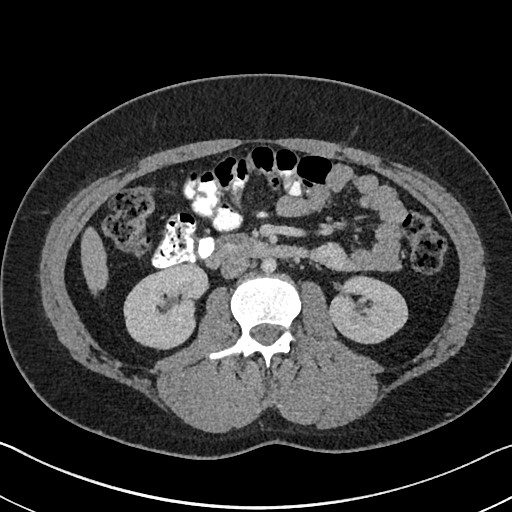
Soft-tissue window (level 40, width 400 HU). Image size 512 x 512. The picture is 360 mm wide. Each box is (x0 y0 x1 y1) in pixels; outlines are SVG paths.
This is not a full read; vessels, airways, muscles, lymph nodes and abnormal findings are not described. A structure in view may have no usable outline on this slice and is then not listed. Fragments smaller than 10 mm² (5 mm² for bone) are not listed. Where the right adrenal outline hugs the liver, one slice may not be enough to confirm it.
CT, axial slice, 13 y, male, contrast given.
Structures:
| Organ or tissue | Where |
|---|---|
| Liver | (80 226 108 296) |
| Large bowel | outline M131 186L153 187L158 190L154 198L155 210L147 217L146 226V230L152 236L153 248L150 253L141 258L117 248L110 238L104 236L101 229V221L108 213L107 200L118 190Z; (151 211 213 268); (164 179 178 195); (401 209 448 276) |
| Right kidney | outline M181 264L199 266L208 279L207 289L194 303L196 321L193 331L179 346L167 350L136 342L128 333L124 322L123 305L126 297L148 275Z |
| Small bowel | outline M260 145L274 149L287 147L300 157L306 154L324 156L334 163L346 164L356 175L373 173L379 185L393 186L406 208L399 223L403 236L399 241L398 259L403 268L345 273L311 259L310 251L325 242L339 244L347 255L355 248L370 250L377 242L374 232L382 217L377 211L360 207L362 194L350 179L340 192L333 191L329 195L317 213L306 217H282L276 213L275 205L284 193L281 190L274 192L266 176L255 170L241 192L244 214L241 228L219 232L206 218L195 213L182 193L188 173L209 168L228 155L243 157L251 148Z; (252 210 269 218) |
| Duodenum | outline M227 233H243L246 237L247 244L251 248L262 243L282 246H296L306 249L309 252V255L294 256L284 259L274 256L249 257L242 254L230 253L217 268H208L204 262L215 250L216 239Z |
| Pancreas | (248 237 260 246) |
| Vertebral canal | (255 324 279 345) |
| Left kidney | outline M354 275L368 276L391 285L406 303L408 317L404 325L393 335L378 343L364 344L353 341L340 333L330 319L328 310L333 298L341 290L344 281Z |
| Bone | outline M266 277L276 278L293 287L300 302L299 312L287 327L278 323L261 322L252 326L248 334L263 346H270L288 332L292 337L289 341V350L273 353L268 365L259 350L248 355L240 351L211 358L210 354L234 346L242 335V328L231 308L232 297L238 287L249 280Z |
| Body surface (skin) | outline M230 74L311 76L379 92L414 108L442 126L467 147L489 173L511 210V364L495 386L468 411L417 437L362 451L326 453L273 444L218 459H189L131 447L75 425L50 409L28 385L1 333L0 264L10 227L31 183L68 140L113 108L172 84Z |